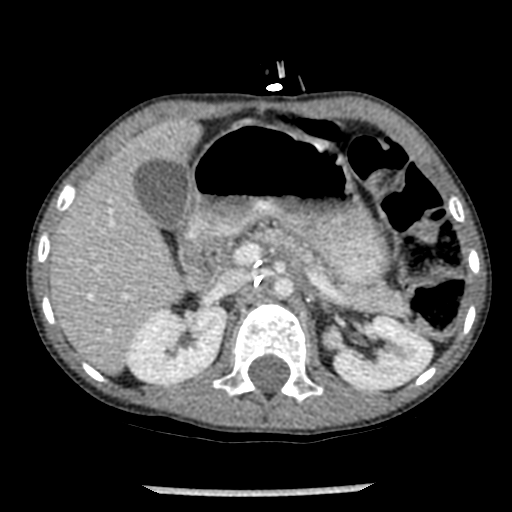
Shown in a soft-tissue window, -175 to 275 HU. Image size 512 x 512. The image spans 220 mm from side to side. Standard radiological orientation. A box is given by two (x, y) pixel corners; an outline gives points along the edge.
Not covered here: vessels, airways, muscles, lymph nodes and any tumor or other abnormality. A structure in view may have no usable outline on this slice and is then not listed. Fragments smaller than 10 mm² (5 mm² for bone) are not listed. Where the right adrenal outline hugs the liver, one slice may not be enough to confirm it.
Axial CT, boy, 5 years old, with intravenous and oral contrast.
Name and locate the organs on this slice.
| Organ or tissue | Where |
|---|---|
| Liver | outline (166, 120) (193, 121) (200, 126) (201, 135) (186, 161) (157, 154) (141, 157) (131, 169) (131, 186) (139, 210) (159, 233) (180, 276) (181, 290) (174, 301) (152, 311) (140, 322) (125, 346) (121, 367) (109, 373) (88, 360) (62, 327) (51, 282) (54, 244) (61, 223) (91, 176) (139, 136) |
| Right kidney | outline (212, 306) (224, 310) (226, 321) (219, 348) (202, 370) (172, 384) (150, 383) (135, 375) (128, 362) (128, 352) (134, 338) (150, 319) (170, 308) (183, 319) (186, 311) (195, 313) (201, 308) |
| Gallbladder | outline (151, 157) (178, 162) (184, 166) (187, 173) (188, 195) (183, 220) (173, 229) (166, 229) (157, 225) (146, 215) (134, 189) (133, 178) (136, 167) (142, 160) |
| Duodenum | (179, 230)-(226, 291) |
| Stomach | outline (248, 118) (299, 130) (332, 144) (345, 156) (364, 203) (384, 231) (388, 266) (381, 276) (371, 281) (354, 281) (291, 227) (273, 216) (257, 219) (232, 239) (228, 239) (221, 229) (209, 227) (182, 237) (190, 209) (191, 169) (197, 154) (225, 130) |
| Pancreas | outline (256, 228) (283, 230) (313, 251) (357, 287) (375, 282) (388, 284) (405, 299) (409, 313) (402, 315) (369, 311) (357, 307) (349, 295) (316, 266) (305, 263) (279, 245) (263, 244) (248, 239) (246, 235) |
| Spinal canal | (251, 357)-(288, 391) |
| Large intestine | outline (259, 108) (366, 120) (394, 137) (424, 168) (445, 200) (463, 247) (465, 294) (455, 330) (447, 343) (417, 331) (403, 320) (413, 314) (408, 296) (392, 281) (386, 226) (372, 206) (346, 152) (338, 144) (315, 133) (255, 117) |
| Left kidney | outline (378, 315) (393, 318) (416, 332) (431, 343) (432, 352) (426, 365) (404, 383) (390, 388) (370, 389) (350, 383) (337, 372) (333, 353) (323, 340) (323, 329) (328, 324) (334, 324) (347, 346) (361, 355) (369, 355) (377, 347) (370, 335) (370, 325) |
| Bones | (38, 235)-(49, 261); (42, 297)-(54, 323); (57, 185)-(74, 209); (83, 363)-(103, 381); outline (262, 304) (281, 306) (297, 319) (306, 345) (304, 373) (322, 389) (313, 399) (304, 398) (299, 401) (282, 392) (281, 389) (290, 376) (290, 367) (281, 357) (271, 352) (256, 357) (248, 366) (247, 374) (254, 389) (231, 395) (220, 387) (214, 387) (214, 381) (226, 377) (234, 366) (233, 349) (240, 326) (247, 315); (416, 368)-(435, 385); (449, 197)-(463, 221); (464, 306)-(475, 333); (468, 250)-(479, 272) |
| Skin surface | outline (275, 91) (353, 91) (377, 97) (407, 115) (439, 149) (471, 200) (489, 255) (489, 306) (471, 351) (441, 387) (408, 411) (366, 427) (317, 435) (221, 433) (129, 413) (98, 400) (55, 361) (38, 333) (30, 310) (26, 281) (28, 246) (35, 219) (47, 194) (65, 169) (109, 124) (146, 100) (174, 93) (267, 95) |